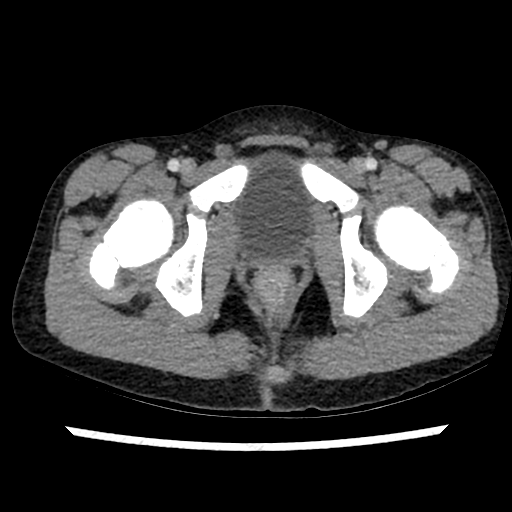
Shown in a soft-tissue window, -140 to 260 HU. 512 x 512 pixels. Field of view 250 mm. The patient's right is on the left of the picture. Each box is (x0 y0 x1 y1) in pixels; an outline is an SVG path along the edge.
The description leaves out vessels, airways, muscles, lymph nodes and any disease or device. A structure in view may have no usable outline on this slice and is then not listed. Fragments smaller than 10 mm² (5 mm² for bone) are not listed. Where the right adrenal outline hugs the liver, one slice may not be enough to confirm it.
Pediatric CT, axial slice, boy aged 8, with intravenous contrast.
Structures:
| Label | Position |
|---|---|
| Bladder | outline M272 149L286 152L297 164L309 201L310 231L307 247L298 258L263 264L250 260L242 250L233 214L248 181L250 166Z; area 16.5 cm² |
| Rectum | (253 265 294 316); area 4.0 cm² |
| Upper right femur | outline M139 199L160 201L171 213L174 222L171 248L165 255L147 265L122 267L117 272L115 286L105 290L90 277V255L120 210L126 204Z; area 11.5 cm² |
| Upper left femur | outline M396 205L412 207L449 240L459 258V270L455 281L446 290L431 293V280L426 271L418 272L403 267L390 260L379 249L374 234L376 220L386 208Z; area 10.8 cm² |
| Remaining bones | outline M190 213L205 221L207 239L201 270L202 307L198 313L184 316L170 305L155 284L161 265L187 239L188 222L186 217Z; outline M235 165L244 166L247 170V175L241 191L234 199L228 202L219 200L215 201L207 211H203L197 206L193 205L190 195V192L193 189L211 177Z; outline M306 163H311L317 166L351 189L358 197L355 206L345 212H342L334 201L328 200L323 202L314 197L307 188L301 173V169Z; outline M354 215L361 217L358 226L360 244L385 266L387 278L382 292L359 317L348 315L344 313L343 309L345 273L340 234L344 219Z |
| Body surface (skin) | outline M262 105L305 108L358 130L438 144L465 156L482 171L510 221L511 239L510 301L486 357L455 375L378 403L331 411L251 412L198 409L142 397L70 372L28 352L13 328L14 293L44 200L64 167L82 153L103 144L186 132L230 112Z |